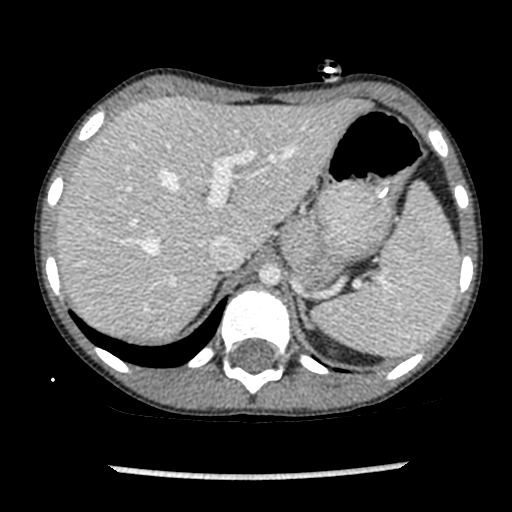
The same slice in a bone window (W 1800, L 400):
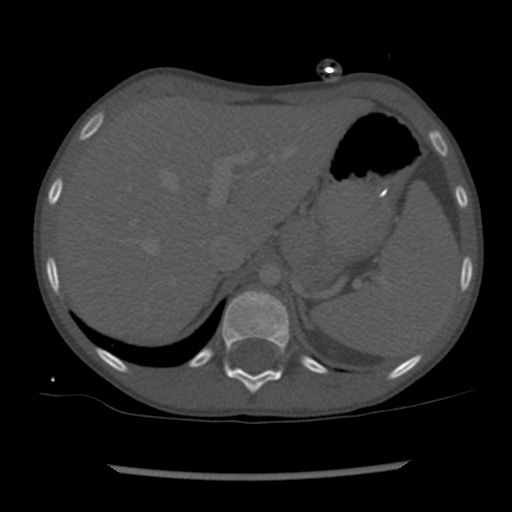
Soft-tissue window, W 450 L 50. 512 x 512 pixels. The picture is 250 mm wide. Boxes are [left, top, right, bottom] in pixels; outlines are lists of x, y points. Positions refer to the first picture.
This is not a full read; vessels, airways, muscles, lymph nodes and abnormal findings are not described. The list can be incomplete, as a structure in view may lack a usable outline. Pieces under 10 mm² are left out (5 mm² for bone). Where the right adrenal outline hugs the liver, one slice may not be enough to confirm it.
Axial CT, male, 6 years old, IV and oral contrast given.
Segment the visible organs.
Spinal canal: [236, 342, 271, 373]. The right lung is at outline 220,303 223,305 221,315 213,334 206,343 186,361 168,367 141,365 127,361 97,345 78,324 79,320 97,333 124,344 142,346 144,348 158,348 170,346 191,336. Liver at outline 171,96 226,105 318,105 348,98 373,102 373,105 344,131 328,164 296,205 279,221 268,225 240,257 219,274 212,290 174,334 162,342 137,343 104,333 80,316 71,305 60,271 59,218 64,194 74,171 100,133 130,106 143,100. Spleen: outline 419,180 433,194 457,243 459,265 451,301 435,329 407,351 382,356 344,345 315,325 311,309 321,302 357,290 370,281 404,210 410,188. The stomach is at outline 374,108 389,112 408,126 423,142 425,154 401,185 391,225 381,243 364,257 349,259 329,280 308,287 302,278 302,268 317,255 321,242 316,194 346,133. Pancreas at [281, 216, 317, 263]. Bones: [45, 257, 59, 293]; [48, 178, 63, 205]; [79, 112, 103, 140]; [95, 348, 127, 372]; [191, 350, 210, 365]; outline 246,291 268,293 280,300 285,306 289,321 289,338 283,352 274,343 261,337 247,337 235,341 228,350 226,349 221,330 225,311 232,299; outline 226,362 231,369 238,367 252,375 256,375 264,370 270,369 274,371 281,370 281,376 276,380 268,380 257,390 251,392 238,379 227,376 224,369 224,365; [301, 356, 327, 374]; [388, 354, 421, 379]; [428, 130, 447, 156]; [454, 185, 468, 207]; [459, 256, 472, 291]. Skin surface at outline 156,68 182,69 253,85 319,84 342,80 354,73 377,74 405,85 431,109 463,156 477,196 482,234 481,277 473,308 461,333 435,365 393,396 352,411 312,417 203,417 171,413 142,403 116,387 79,356 54,323 38,283 34,258 34,219 38,196 54,156 78,119 126,79.